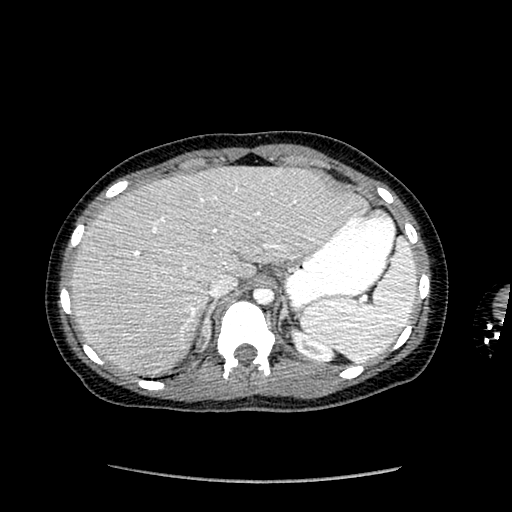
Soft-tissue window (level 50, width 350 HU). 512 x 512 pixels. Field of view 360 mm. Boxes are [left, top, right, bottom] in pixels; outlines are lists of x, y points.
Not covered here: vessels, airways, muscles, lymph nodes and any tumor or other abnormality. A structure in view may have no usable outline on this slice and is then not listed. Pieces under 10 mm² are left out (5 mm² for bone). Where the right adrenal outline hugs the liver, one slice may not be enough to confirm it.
Axial CT, girl aged 16, with intravenous and oral contrast.
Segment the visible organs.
Liver: outline 232,166 297,168 352,192 367,203 349,214 305,255 258,263 255,273 249,277 223,275 216,278 207,291 189,350 171,371 143,376 118,367 89,342 74,311 72,272 82,237 109,204 137,188 191,172. Right adrenal gland: outline 214,301 216,302 216,304 210,317 210,339 206,347 200,351 198,349 195,349 195,347 200,335 205,313 209,305. The spinal canal is at [234, 344, 256, 363]. The left adrenal gland is at outline 282,296 285,297 291,321 290,322 285,317 282,320 281,334 278,330 278,320 281,312. Stomach: outline 367,208 385,211 395,225 391,254 379,279 361,293 322,297 293,311 283,286 285,271 310,256 348,217. The left kidney is at outline 293,329 300,330 311,338 328,347 332,350 333,357 329,360 316,360 303,355 294,344 292,338. The spleen is at outline 400,236 407,241 413,257 415,290 407,320 386,350 368,359 352,359 302,327 300,312 314,303 334,298 368,303 390,266. The bones are at [60, 289, 70, 313]; [71, 224, 84, 246]; [83, 345, 102, 364]; outline 119,181 127,182 126,187 118,194 112,197 108,197 106,195 108,189; [139, 380, 163, 390]; outline 241,301 257,306 264,315 266,322 269,322 268,329 274,336 274,342 267,356 270,372 264,375 263,371 258,368 260,365 253,362 257,355 256,348 249,343 242,343 234,350 233,356 238,361 238,364 230,369 227,378 225,378 223,374 226,362 218,351 217,340 221,330 222,318 227,309 233,303; [340, 365, 363, 378]; [377, 187, 393, 203]; [394, 325, 411, 348]; [405, 223, 417, 243]; [419, 275, 429, 298]. Skin surface: outline 272,130 312,132 345,142 391,173 422,205 439,237 447,268 445,320 428,364 413,379 369,397 336,407 294,413 207,413 128,407 96,396 63,359 46,316 44,296 48,263 64,220 100,177 144,150 202,134; [473, 283, 510, 353].